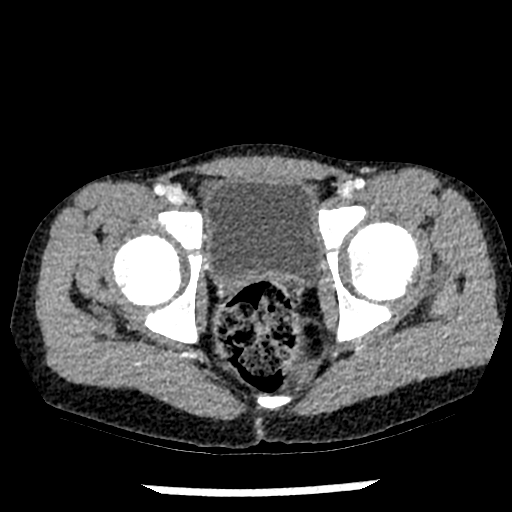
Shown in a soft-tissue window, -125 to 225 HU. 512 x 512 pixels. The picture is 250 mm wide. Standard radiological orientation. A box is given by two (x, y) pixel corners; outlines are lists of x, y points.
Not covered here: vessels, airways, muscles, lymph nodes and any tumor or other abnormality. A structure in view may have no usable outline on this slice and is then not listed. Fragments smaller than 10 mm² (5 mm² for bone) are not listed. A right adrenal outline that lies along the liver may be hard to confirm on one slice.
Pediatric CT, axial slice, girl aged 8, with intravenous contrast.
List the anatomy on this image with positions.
Right femoral head at outline (146, 234) (158, 235) (166, 239) (175, 249) (178, 259) (180, 282) (177, 291) (163, 303) (154, 306) (132, 303) (124, 295) (114, 276) (114, 261) (121, 247) (129, 240). Small intestine at (187, 177)-(198, 186); (197, 178)-(220, 198); (310, 183)-(321, 194). Urinary bladder at outline (234, 177) (294, 177) (302, 179) (311, 188) (322, 252) (314, 284) (306, 285) (287, 273) (277, 271) (242, 272) (226, 282) (215, 279) (210, 265) (204, 203) (214, 185). Rectum at outline (261, 280) (271, 280) (289, 291) (301, 330) (295, 369) (287, 384) (271, 395) (258, 393) (232, 377) (221, 365) (212, 337) (212, 316) (216, 309) (246, 286). Uterus and cervix at outline (262, 272) (283, 274) (289, 276) (291, 279) (289, 281) (282, 282) (269, 278) (261, 278) (243, 285) (232, 293) (228, 293) (225, 290) (226, 285) (233, 282) (242, 274). The left femoral head is at outline (374, 222) (389, 222) (402, 227) (414, 238) (420, 250) (419, 264) (407, 291) (399, 297) (383, 301) (372, 299) (358, 291) (350, 276) (348, 246) (362, 228). Other bones at outline (191, 255) (201, 257) (201, 266) (197, 279) (193, 309) (196, 338) (189, 343) (172, 339) (153, 331) (147, 326) (146, 318) (149, 314) (165, 307) (185, 291) (190, 280) (189, 257); (158, 211)-(201, 249); (259, 396)-(287, 407); outline (345, 206) (359, 206) (365, 213) (344, 236) (335, 250) (340, 281) (352, 296) (358, 299) (366, 297) (375, 300) (384, 306) (390, 315) (387, 320) (364, 334) (352, 339) (341, 340) (338, 337) (340, 319) (338, 295) (328, 264) (329, 251) (320, 231) (318, 215) (321, 210) (334, 210). Skin surface at outline (238, 144) (282, 144) (350, 160) (419, 164) (459, 179) (481, 197) (510, 247) (510, 301) (489, 359) (474, 386) (464, 396) (421, 418) (369, 437) (318, 445) (268, 444) (241, 449) (198, 447) (137, 435) (62, 411) (44, 397) (28, 371) (12, 328) (12, 310) (22, 261) (41, 221) (68, 195) (103, 176).